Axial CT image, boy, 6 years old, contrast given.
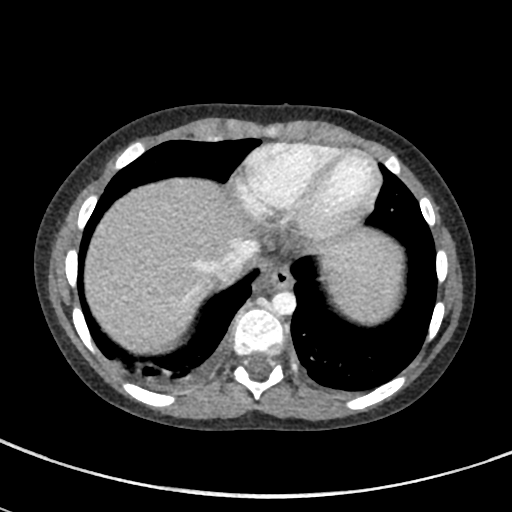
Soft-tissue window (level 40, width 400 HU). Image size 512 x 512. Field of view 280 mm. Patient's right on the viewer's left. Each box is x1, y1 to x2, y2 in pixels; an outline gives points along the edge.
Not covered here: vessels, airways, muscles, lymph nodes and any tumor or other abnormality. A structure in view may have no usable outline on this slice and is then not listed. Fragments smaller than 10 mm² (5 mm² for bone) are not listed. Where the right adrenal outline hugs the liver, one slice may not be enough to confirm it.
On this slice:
| Organ or tissue | Where |
|---|---|
| Right lung | outline [174, 140, 255, 140, 257, 144, 222, 181, 206, 175, 169, 175, 130, 187, 115, 198, 101, 214, 82, 255, 84, 230, 110, 181, 149, 150]; outline [86, 310, 97, 327, 98, 331, 113, 346, 115, 351, 112, 355, 108, 356, 98, 346, 90, 330]; outline [250, 275, 252, 275, 252, 277, 247, 284, 249, 294, 233, 314, 225, 332, 213, 350, 201, 360, 199, 360, 201, 356, 198, 355, 194, 363, 184, 360, 184, 356, 199, 334, 206, 316, 206, 307, 209, 303, 216, 296, 239, 284] |
| Liver | outline [171, 178, 199, 179, 223, 186, 243, 213, 270, 230, 276, 246, 268, 256, 232, 283, 203, 299, 179, 345, 160, 353, 135, 354, 112, 338, 93, 315, 84, 283, 86, 258, 98, 225, 120, 198, 135, 188]; outline [360, 227, 376, 230, 392, 239, 398, 245, 403, 259, 399, 261, 385, 259, 368, 263, 332, 266, 324, 269, 321, 257, 317, 252, 305, 252, 302, 250, 304, 241, 314, 243, 326, 242] |
| Heart | outline [270, 143, 346, 148, 368, 153, 381, 175, 372, 209, 353, 229, 321, 241, 296, 237, 256, 220, 239, 207, 227, 185, 231, 175, 255, 149] |
| Vertebral canal | outline [255, 353, 261, 353, 265, 355, 269, 360, 270, 373, 261, 379, 255, 379, 250, 376, 244, 366, 247, 357] |
| Esophagus | outline [277, 268, 283, 268, 286, 270, 290, 278, 290, 284, 282, 289, 276, 288, 270, 281, 270, 274, 272, 270] |
| Left lung | outline [381, 164, 411, 190, 431, 229, 436, 246, 437, 300, 422, 350, 397, 376, 368, 391, 327, 389, 305, 374, 292, 346, 289, 324, 296, 299, 290, 269, 301, 258, 315, 260, 331, 299, 353, 320, 370, 324, 393, 311, 402, 289, 402, 252, 393, 241, 366, 222, 380, 188] |
| Spleen | outline [386, 261, 396, 262, 400, 271, 397, 298, 392, 310, 383, 318, 372, 322, 350, 316, 334, 300, 328, 281, 328, 271, 332, 268] |
| Bone | outline [70, 251, 75, 252, 77, 261, 76, 276, 73, 285, 68, 281, 65, 272, 65, 260]; outline [76, 308, 81, 312, 83, 316, 93, 350, 91, 350, 83, 342, 77, 332, 73, 321, 73, 312]; x1=77 y1=196 x2=96 y2=227; outline [137, 143, 141, 145, 143, 150, 135, 158, 125, 165, 121, 167, 116, 167, 116, 162, 118, 158, 128, 148]; outline [125, 384, 132, 384, 150, 392, 170, 396, 173, 398, 173, 401, 163, 406, 155, 406, 145, 403, 131, 395, 124, 388]; outline [278, 365, 281, 368, 282, 377, 280, 380, 264, 389, 257, 398, 254, 396, 253, 392, 247, 386, 236, 379, 236, 376, 234, 374, 236, 369, 240, 366, 245, 370, 248, 375, 248, 378, 251, 381, 263, 383, 269, 379, 270, 374]; outline [251, 310, 264, 310, 272, 315, 281, 326, 282, 338, 280, 342, 272, 343, 264, 350, 253, 349, 246, 353, 239, 353, 235, 347, 236, 329, 242, 316]; outline [398, 378, 403, 378, 403, 383, 394, 392, 383, 399, 360, 409, 353, 409, 348, 406, 348, 403, 352, 400, 367, 395, 379, 387]; x1=385 y1=157 x2=399 y2=173; x1=420 y1=198 x2=434 y2=224; x1=430 y1=303 x2=444 y2=337; x1=437 y1=251 x2=447 y2=281 |
| Body surface (skin) | outline [208, 103, 301, 104, 349, 110, 401, 135, 427, 158, 442, 177, 461, 211, 471, 239, 475, 295, 469, 324, 457, 352, 440, 377, 414, 402, 386, 417, 335, 429, 186, 429, 144, 419, 116, 407, 96, 394, 70, 366, 48, 327, 34, 278, 36, 237, 50, 201, 78, 163, 122, 126, 160, 110] |